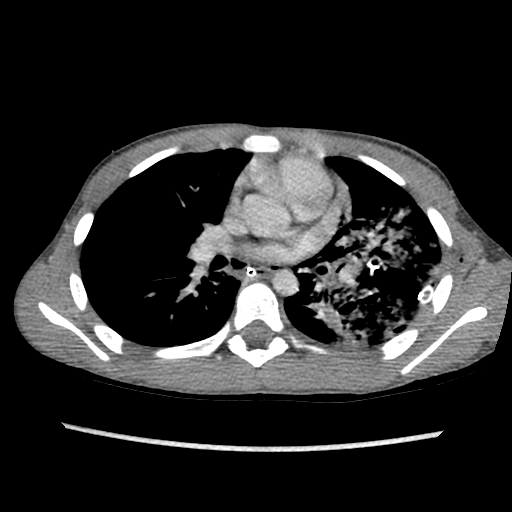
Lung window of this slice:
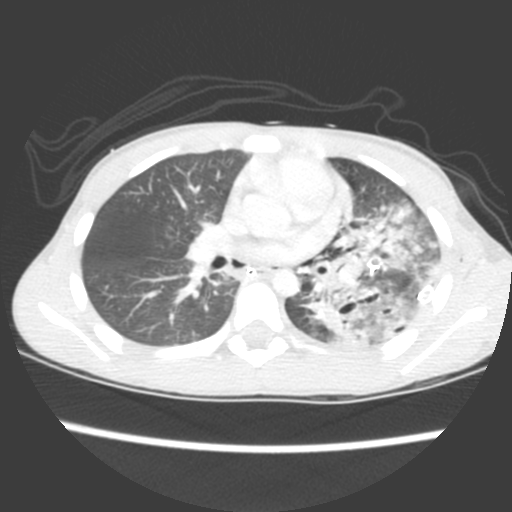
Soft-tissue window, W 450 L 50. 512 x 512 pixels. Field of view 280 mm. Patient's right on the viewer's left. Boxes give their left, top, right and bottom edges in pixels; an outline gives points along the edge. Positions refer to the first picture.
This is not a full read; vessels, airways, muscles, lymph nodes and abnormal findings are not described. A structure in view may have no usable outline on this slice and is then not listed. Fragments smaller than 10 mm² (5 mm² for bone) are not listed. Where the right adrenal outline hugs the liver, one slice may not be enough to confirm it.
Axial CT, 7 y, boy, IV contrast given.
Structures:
Spinal canal: outline (253, 323) (263, 324) (269, 330) (269, 338) (266, 343) (261, 346) (252, 346) (245, 340) (245, 331) (247, 327)
Right lung: outline (228, 148) (238, 148) (251, 156) (233, 183) (221, 220) (203, 223) (201, 232) (190, 245) (187, 257) (194, 264) (189, 273) (190, 279) (179, 291) (177, 299) (190, 294) (195, 297) (202, 277) (210, 272) (223, 272) (239, 282) (229, 317) (212, 335) (182, 345) (151, 346) (126, 339) (98, 315) (82, 281) (80, 253) (96, 211) (126, 180) (165, 158)
Left lung: outline (339, 153) (360, 160) (411, 191) (443, 250) (433, 276) (417, 294) (419, 308) (413, 320) (375, 349) (357, 345) (332, 348) (310, 343) (290, 327) (282, 307) (282, 299) (298, 289) (292, 266) (317, 252) (328, 241) (341, 215) (348, 209) (346, 186) (324, 167) (326, 156) with a hole (349, 264) (356, 269) (356, 274) (354, 282) (345, 285) (339, 282) (337, 275)
Heart: outline (274, 153) (303, 155) (322, 164) (335, 180) (340, 201) (337, 224) (328, 241) (310, 257) (286, 265) (267, 265) (249, 258) (234, 242) (228, 225) (228, 202) (241, 173) (252, 160)
Esophagus: left=244, top=267, right=268, bottom=278
Bones: outline (40, 302) (45, 304) (75, 326) (96, 347) (106, 354) (108, 359) (101, 359) (76, 333) (70, 329) (51, 322) (39, 308) (38, 304); outline (73, 274) (80, 279) (86, 294) (86, 302) (82, 309) (80, 309) (77, 306) (71, 293) (69, 282) (70, 276); outline (86, 214) (90, 214) (93, 217) (91, 225) (85, 237) (79, 243) (76, 244) (74, 243) (74, 232) (78, 222); outline (97, 325) (106, 326) (119, 335) (121, 338) (121, 342) (119, 345) (121, 352) (120, 353) (111, 350) (96, 335) (94, 329); outline (170, 148) (176, 148) (176, 150) (173, 153) (159, 159) (140, 172) (134, 175) (130, 175) (132, 169) (140, 162) (155, 153); outline (227, 324) (229, 325) (229, 330) (226, 336) (217, 347) (207, 355) (196, 355) (185, 358) (164, 358) (158, 354) (163, 349) (176, 346) (184, 346) (210, 338) (216, 335); outline (235, 335) (240, 336) (244, 341) (247, 351) (255, 349) (267, 350) (270, 343) (277, 337) (280, 337) (287, 345) (287, 347) (283, 352) (266, 360) (261, 365) (254, 366) (230, 349) (228, 340); outline (256, 283) (266, 286) (275, 297) (279, 319) (282, 324) (282, 328) (279, 331) (274, 331) (262, 319) (259, 318) (253, 319) (243, 327) (236, 329) (234, 319) (237, 312) (237, 301) (240, 293) (244, 288); outline (254, 135) (272, 136) (277, 140) (279, 146) (275, 151) (254, 151) (251, 149) (246, 149) (244, 146) (245, 141) (249, 137); outline (360, 156) (366, 156) (381, 162) (399, 175) (404, 182) (402, 184) (397, 183) (363, 161); outline (408, 330) (416, 331) (416, 338) (413, 342) (399, 355) (391, 359) (385, 359) (386, 354) (383, 348) (386, 343) (392, 338); outline (480, 306) (486, 309) (487, 313) (484, 317) (478, 320) (466, 322) (456, 328) (431, 353) (409, 371) (404, 374) (402, 373) (401, 371) (410, 362) (445, 333) (450, 326) (453, 325) (468, 310); outline (431, 208) (437, 211) (447, 224) (452, 239) (450, 245) (448, 245) (438, 235) (430, 221) (428, 216) (428, 210); outline (447, 275) (450, 276) (452, 280) (450, 293) (443, 307) (438, 312) (435, 312) (434, 292) (441, 280)
Skin surface: outline (207, 123) (356, 132) (398, 142) (430, 160) (444, 174) (474, 220) (510, 252) (510, 301) (491, 350) (463, 369) (386, 391) (357, 395) (177, 393) (107, 379) (38, 352) (24, 338) (16, 323) (16, 290) (27, 269) (56, 233) (89, 174) (109, 154) (139, 138) (179, 126)